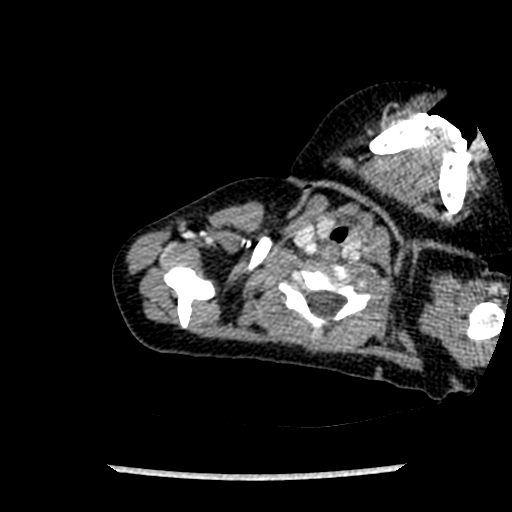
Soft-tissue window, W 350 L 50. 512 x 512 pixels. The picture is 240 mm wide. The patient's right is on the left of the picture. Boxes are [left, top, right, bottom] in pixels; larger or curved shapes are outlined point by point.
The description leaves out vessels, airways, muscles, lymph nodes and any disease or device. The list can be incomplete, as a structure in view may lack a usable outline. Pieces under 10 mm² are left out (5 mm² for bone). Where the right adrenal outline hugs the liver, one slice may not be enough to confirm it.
Axial CT image, boy, 2 years old, IV contrast given.
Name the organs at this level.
Spinal canal and esophagus.
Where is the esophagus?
At [321, 244, 339, 262].
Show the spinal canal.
Outline 319,292 326,292 332,294 339,301 337,310 330,317 317,317 311,310 311,298.
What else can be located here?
- Skeleton: outline 179,266 193,270 199,278 208,281 214,290 214,294 207,299 199,300 194,298 192,300 190,304 190,318 185,327 180,323 177,312 179,296 177,292 164,280 164,276 170,270; [249, 237, 270, 268]; outline 281,283 285,283 302,295 310,313 321,320 321,322 318,325 316,325 311,320 308,319 297,309 288,307 286,304 287,296 279,287; [301, 271, 335, 290]; outline 345,286 349,286 356,294 366,294 369,297 363,308 348,314 342,318 337,319 336,316 348,302 347,297 340,293 338,289; outline 417,113 425,113 429,116 437,115 444,121 439,121 433,128 426,125 423,129 427,133 418,145 390,154 377,154 370,149 370,143 384,130 391,127 392,123 395,125 402,120 411,119; outline 455,129 458,130 461,137 467,142 465,150 471,155 471,158 466,166 467,179 462,205 456,212 446,215 449,210 442,200 438,182 441,168 444,163 443,155 457,152 453,146 453,144 456,143 453,139; outline 485,302 491,302 495,304 502,311 502,321 500,323 500,329 495,335 489,338 476,340 471,338 467,332 470,326 470,314 476,306
- Outer skin contour: outline 397,80 422,82 439,90 443,115 487,150 510,210 510,253 501,262 510,277 510,303 489,359 473,386 456,395 432,398 386,383 322,369 164,353 146,346 133,335 114,296 112,269 120,249 135,232 221,186 284,171 334,106 363,88